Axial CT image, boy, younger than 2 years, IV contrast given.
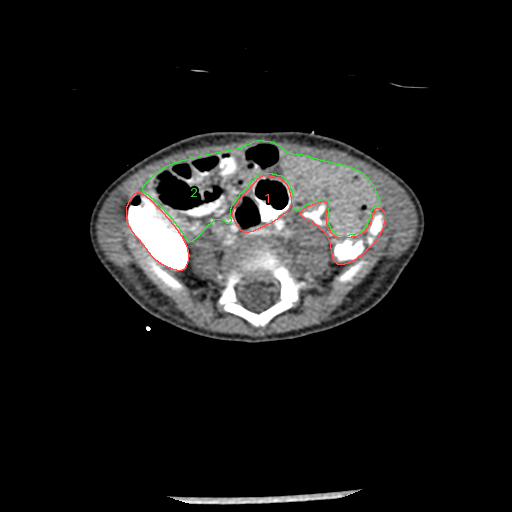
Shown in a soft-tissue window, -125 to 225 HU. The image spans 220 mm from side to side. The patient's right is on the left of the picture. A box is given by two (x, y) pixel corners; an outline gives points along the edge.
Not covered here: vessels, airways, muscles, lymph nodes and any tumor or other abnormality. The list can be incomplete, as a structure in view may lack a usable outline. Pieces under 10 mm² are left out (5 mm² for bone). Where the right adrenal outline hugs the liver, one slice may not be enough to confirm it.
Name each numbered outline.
1: large intestine
2: small intestine
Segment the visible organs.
Small intestine: outline (257, 140) (274, 142) (287, 152) (360, 171) (373, 184) (381, 205) (373, 207) (362, 231) (336, 235) (327, 221) (329, 204) (326, 199) (309, 203) (296, 211) (288, 182) (280, 175) (260, 173) (231, 206) (229, 223) (215, 219) (189, 241) (164, 210) (142, 190) (155, 173) (169, 164) (239, 148)
Large intestine: outline (136, 192) (140, 192) (149, 198) (182, 236) (189, 254) (184, 269) (172, 269) (155, 260) (129, 228) (126, 220) (126, 206); outline (262, 175) (281, 178) (287, 184) (291, 196) (291, 205) (285, 213) (271, 223) (253, 231) (243, 232) (236, 225) (232, 217) (232, 211) (241, 196); outline (321, 201) (327, 203) (326, 223) (330, 231) (337, 237) (350, 237) (360, 234) (370, 223) (374, 209) (381, 208) (385, 213) (385, 219) (383, 228) (375, 242) (356, 259) (348, 263) (337, 264) (332, 258) (330, 242) (324, 232) (300, 215) (300, 211) (303, 208)
Bones: outline (152, 262) (175, 280) (180, 286) (176, 288) (167, 284) (154, 271) (152, 268); outline (267, 255) (275, 260) (273, 266) (274, 269) (280, 267) (284, 268) (292, 281) (298, 285) (296, 290) (297, 299) (292, 302) (290, 307) (277, 313) (263, 325) (255, 325) (246, 318) (227, 311) (224, 308) (225, 305) (220, 303) (220, 299) (228, 286) (230, 278) (233, 276) (237, 280) (232, 285) (235, 295) (235, 304) (241, 306) (249, 312) (259, 315) (278, 303) (281, 300) (281, 282) (274, 274) (273, 269) (259, 264) (268, 257); (340, 264)-(359, 280)
Skin surface: outline (212, 132) (241, 132) (255, 136) (284, 132) (319, 134) (368, 154) (394, 172) (411, 189) (419, 203) (423, 231) (413, 256) (385, 295) (370, 309) (344, 323) (309, 335) (277, 341) (228, 341) (206, 337) (167, 323) (143, 309) (114, 280) (98, 258) (90, 235) (92, 214) (104, 191) (129, 168) (177, 142)